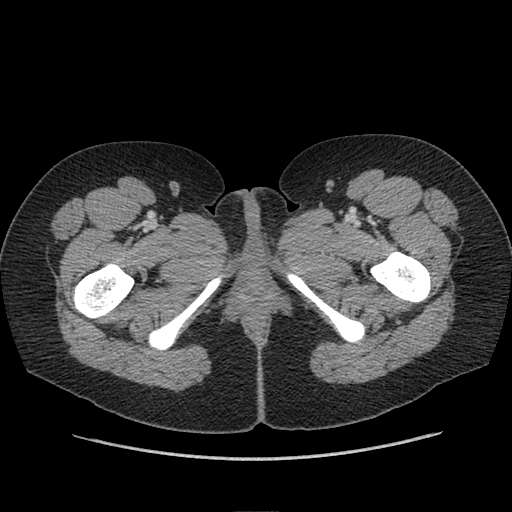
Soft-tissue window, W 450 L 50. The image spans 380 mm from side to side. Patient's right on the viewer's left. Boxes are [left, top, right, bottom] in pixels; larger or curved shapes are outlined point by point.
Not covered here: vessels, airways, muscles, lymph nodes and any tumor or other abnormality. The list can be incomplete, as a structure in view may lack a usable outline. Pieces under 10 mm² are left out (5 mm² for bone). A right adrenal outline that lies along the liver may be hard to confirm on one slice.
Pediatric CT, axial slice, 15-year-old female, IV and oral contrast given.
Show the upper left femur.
At [370, 251, 430, 301].
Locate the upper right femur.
At [75, 264, 133, 317].
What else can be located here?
- Remaining bones: outline 215,278 219,279 217,287 184,321 177,331 173,342 165,349 159,349 154,347 150,343 150,334 154,330 159,329 179,315 199,296 208,283; outline 290,274 294,274 300,278 316,296 338,313 351,320 359,322 363,326 363,335 361,338 353,342 345,339 330,318 291,282 288,277
- Body surface (skin): outline 360,134 409,136 440,148 475,179 509,233 510,293 493,349 480,367 438,385 406,405 358,423 312,430 258,425 240,433 187,433 144,425 101,409 39,378 28,369 14,338 2,297 0,247 24,199 58,162 98,144 162,142 199,154 214,166 229,188 239,190 273,186 289,163 310,146